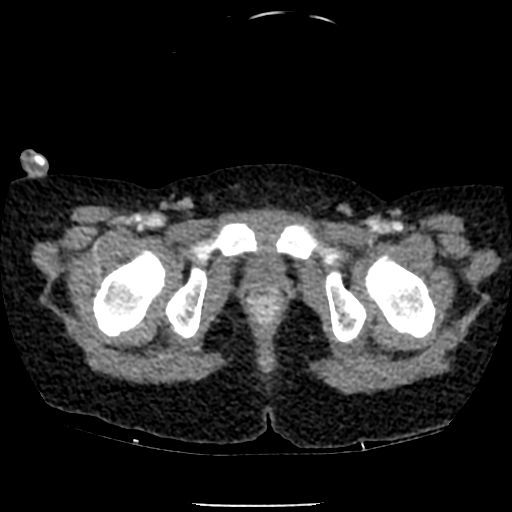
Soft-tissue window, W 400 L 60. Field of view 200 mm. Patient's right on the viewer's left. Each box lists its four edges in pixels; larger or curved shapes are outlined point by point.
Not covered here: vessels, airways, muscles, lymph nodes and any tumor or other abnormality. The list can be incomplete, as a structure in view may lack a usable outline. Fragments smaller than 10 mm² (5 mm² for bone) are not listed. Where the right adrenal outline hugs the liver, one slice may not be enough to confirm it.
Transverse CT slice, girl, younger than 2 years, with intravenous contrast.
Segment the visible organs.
| Structure | Location |
|---|---|
| Bladder | left=246, top=258, right=283, bottom=279 |
| Rectum | left=248, top=286, right=284, bottom=323 |
| Upper right femur | outline (145, 249) (154, 254) (163, 265) (165, 282) (151, 300) (141, 320) (128, 330) (114, 337) (109, 336) (99, 327) (93, 311) (94, 299) (100, 284) (111, 272) (140, 255) |
| Upper left femur | outline (384, 255) (417, 276) (427, 287) (435, 314) (431, 330) (423, 337) (414, 337) (394, 329) (366, 289) (365, 276) (369, 267) |
| Remaining bones | left=166, top=268, right=206, bottom=337; outline (234, 223) (245, 224) (254, 233) (254, 238) (256, 242) (256, 249) (254, 251) (247, 250) (233, 255) (224, 255) (218, 247) (215, 247) (207, 254) (207, 257) (205, 259) (201, 259) (198, 257) (195, 248) (204, 245) (210, 245) (218, 237) (224, 226); left=276, top=225, right=316, bottom=259; outline (332, 272) (337, 272) (340, 275) (343, 287) (363, 306) (366, 314) (357, 335) (344, 342) (340, 341) (332, 330) (329, 302) (325, 286) (326, 279); left=326, top=254, right=337, bottom=263 |
| Body surface (skin) | outline (30, 157) (38, 157) (72, 174) (144, 185) (164, 184) (239, 165) (282, 163) (341, 176) (388, 196) (449, 185) (489, 186) (510, 206) (506, 210) (511, 240) (507, 298) (510, 307) (481, 375) (457, 412) (433, 433) (408, 441) (311, 449) (265, 436) (236, 445) (200, 446) (125, 430) (73, 414) (53, 405) (39, 390) (1, 307) (4, 298) (0, 240) (5, 209) (1, 209) (1, 205) (22, 164) |